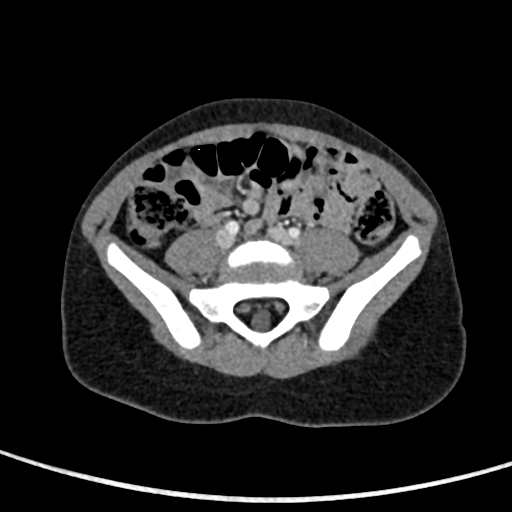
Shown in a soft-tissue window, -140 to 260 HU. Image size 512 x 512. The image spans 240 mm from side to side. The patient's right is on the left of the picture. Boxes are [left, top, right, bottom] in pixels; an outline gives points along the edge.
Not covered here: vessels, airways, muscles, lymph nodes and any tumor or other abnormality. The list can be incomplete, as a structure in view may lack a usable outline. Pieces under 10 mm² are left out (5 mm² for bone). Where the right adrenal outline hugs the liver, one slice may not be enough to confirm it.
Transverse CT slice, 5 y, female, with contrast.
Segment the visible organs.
Large intestine: outline 152,163 165,164 169,179 187,177 193,180 201,188 205,201 194,210 186,225 171,229 162,236 161,246 146,250 139,249 129,242 125,235 125,221 132,185 140,171; [244, 218, 263, 233]; outline 377,188 384,189 392,198 395,225 388,235 379,243 375,245 366,245 356,238 353,227 354,217 362,199
Small intestine: outline 257,131 338,148 371,166 378,183 357,202 349,233 306,223 292,216 268,222 237,205 223,208 213,225 206,227 198,222 194,215 208,201 206,192 191,175 170,177 169,165 161,157 179,148
Skeleton: outline 112,243 140,269 171,291 199,336 199,343 196,346 192,348 182,346 175,339 164,319 148,298 108,261 107,251; outline 288,280 305,286 326,288 328,298 312,316 297,321 263,347 256,345 224,321 212,321 190,300 190,292 193,289 213,289 229,283 276,284 with a hole 256,296 282,297 290,306 284,319 266,333 253,332 232,313 233,305 238,300; outline 260,240 265,240 277,244 283,248 288,253 291,261 286,264 281,264 274,261 252,261 234,267 228,263 228,258 230,254 239,246 250,241 256,242; outline 410,235 417,239 419,255 389,279 369,300 357,315 347,339 341,346 335,350 323,349 319,343 321,333 347,289 384,266
Outer skin contour: outline 227,98 285,98 328,108 388,145 426,182 447,227 466,333 466,355 461,374 451,391 435,406 405,421 371,427 306,427 262,418 196,425 161,419 99,395 82,385 70,372 61,344 60,293 68,240 85,198 107,168 147,133 186,110